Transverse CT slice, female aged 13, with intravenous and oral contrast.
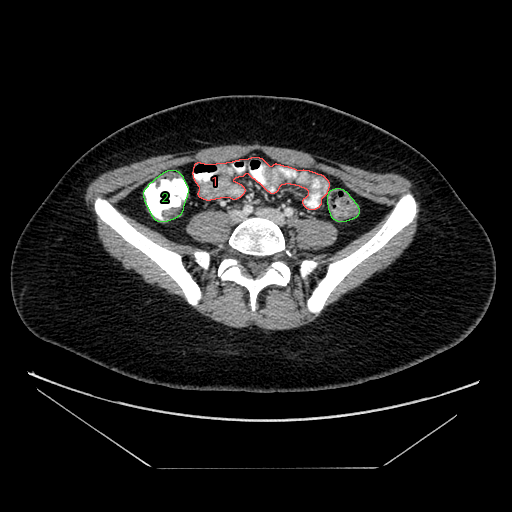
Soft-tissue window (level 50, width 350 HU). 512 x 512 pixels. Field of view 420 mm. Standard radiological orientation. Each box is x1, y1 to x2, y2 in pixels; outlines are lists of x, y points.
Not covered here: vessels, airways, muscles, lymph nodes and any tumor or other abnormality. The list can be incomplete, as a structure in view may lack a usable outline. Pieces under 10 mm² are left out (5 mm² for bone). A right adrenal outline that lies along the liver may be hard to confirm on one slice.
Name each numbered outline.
1: small intestine
2: large intestine
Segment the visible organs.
- Small intestine: outline [251, 157, 262, 158, 270, 166, 276, 163, 323, 175, 328, 180, 329, 187, 319, 207, 308, 209, 303, 205, 302, 200, 308, 194, 303, 187, 286, 183, 282, 184, 276, 192, 270, 193, 247, 173, 233, 180, 245, 189, 244, 193, 236, 199, 221, 197, 206, 200, 198, 196, 199, 187, 192, 174, 195, 163, 225, 163]
- Large intestine: x1=143 y1=170 x2=188 y2=221; x1=327 y1=188 x2=359 y2=221
- Skeleton: outline [98, 199, 106, 201, 142, 235, 180, 256, 184, 269, 199, 288, 200, 297, 195, 304, 188, 301, 180, 286, 169, 274, 141, 250, 124, 239, 100, 217, 95, 209, 95, 203]; x1=195 y1=252 x2=209 y2=268; outline [225, 259, 235, 260, 235, 265, 239, 269, 240, 274, 248, 279, 258, 280, 262, 278, 275, 262, 281, 262, 286, 265, 289, 269, 290, 277, 285, 285, 271, 283, 264, 286, 257, 293, 255, 308, 253, 310, 250, 304, 251, 302, 249, 290, 245, 286, 233, 280, 224, 280, 218, 275, 218, 268]; x1=229 y1=218 x2=284 y2=255; x1=301 y1=260 x2=315 y2=276; outline [407, 195, 412, 197, 416, 206, 412, 220, 378, 250, 355, 266, 330, 292, 323, 306, 318, 311, 309, 309, 308, 300, 326, 276, 330, 264, 349, 256, 370, 240, 387, 221, 399, 201]
- Outer skin contour: outline [238, 94, 300, 98, 336, 108, 391, 133, 435, 166, 484, 229, 495, 258, 495, 286, 491, 300, 481, 320, 463, 340, 414, 367, 354, 387, 311, 393, 249, 393, 240, 390, 206, 393, 180, 391, 129, 379, 42, 340, 24, 324, 10, 286, 14, 249, 28, 221, 64, 173, 101, 140, 140, 118, 193, 100]